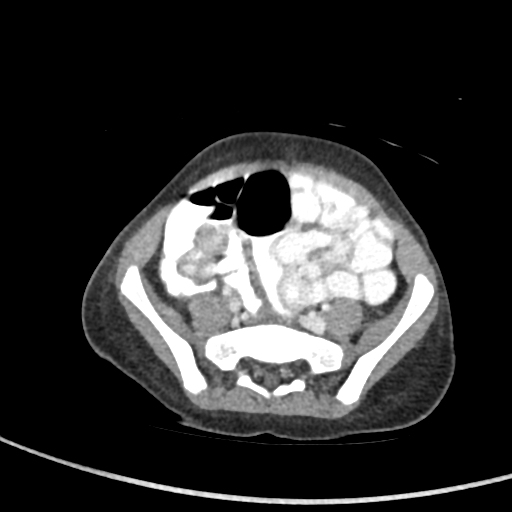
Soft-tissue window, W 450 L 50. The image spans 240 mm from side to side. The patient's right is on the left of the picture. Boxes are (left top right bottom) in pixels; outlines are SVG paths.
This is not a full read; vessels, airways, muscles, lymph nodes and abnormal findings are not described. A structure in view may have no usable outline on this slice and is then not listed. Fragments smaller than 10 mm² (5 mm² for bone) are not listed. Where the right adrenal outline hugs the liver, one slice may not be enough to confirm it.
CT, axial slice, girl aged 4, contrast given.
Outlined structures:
| Structure | Location |
|---|---|
| Large intestine | outline M162 254L170 257L175 262L182 274L194 280L204 281L209 278L216 277L218 279L217 287L211 291L200 293L184 299L171 295L163 287L159 277V260Z; outline M269 167L283 171L291 185L292 221L289 228L275 240L274 252L281 262L296 269V274L281 284L282 299L296 312L294 318L278 317L271 310L257 276L250 247L234 222V207L244 180L250 173Z |
| Small intestine | outline M240 174H245V177L233 202L232 221L247 245L263 296V307L254 317L247 312L237 292L222 283L218 275L196 279L184 273L163 249L166 221L181 199L199 188Z; outline M290 172L305 174L338 188L391 226V267L397 285L385 302L371 305L350 297H335L296 308L286 301L283 285L299 272L295 265L282 261L276 252L277 240L290 230L294 222Z |
| Bones | outline M132 265L137 267L143 289L154 310L162 321L185 340L191 348L195 365L206 384V387L197 393H192L185 388L177 362L159 331L141 310L122 293L120 286L128 268Z; outline M270 324L285 326L338 345L343 354L340 366L337 369L315 373L304 358L279 363L242 356L232 369L224 370L205 354V345L212 336L239 328Z; (237 373 269 397); (273 379 304 395); outline M420 273L427 278L433 287L431 299L416 320L376 363L367 377L358 398L350 404L343 403L336 397L339 390L359 358L377 347L394 330L410 300L415 277Z |
| Skin surface | outline M255 130L322 136L357 150L380 169L425 234L447 291L455 360L445 394L419 422L395 431L317 444L276 437L235 438L208 433L178 420L90 345L82 323L83 297L96 266L118 233L197 153L227 136Z |